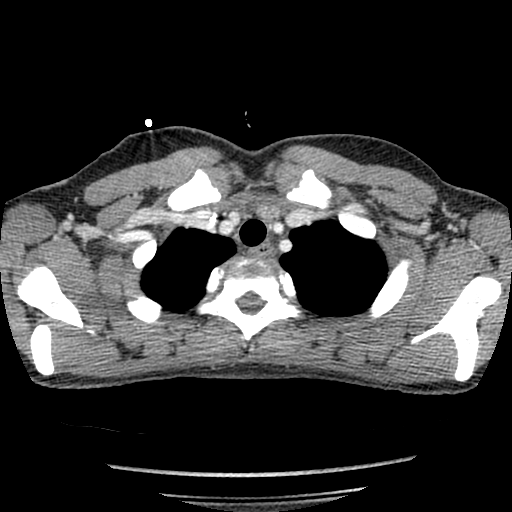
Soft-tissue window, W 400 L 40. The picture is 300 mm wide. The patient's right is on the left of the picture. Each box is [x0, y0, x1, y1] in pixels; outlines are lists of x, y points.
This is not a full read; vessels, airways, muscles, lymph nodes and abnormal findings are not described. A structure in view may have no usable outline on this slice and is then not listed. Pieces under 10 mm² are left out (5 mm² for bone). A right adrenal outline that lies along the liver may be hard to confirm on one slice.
Axial CT image, male, 14 years old.
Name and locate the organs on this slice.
- Right lung: outline 179,228 201,230 228,238 234,244 235,250 211,269 198,300 186,309 175,311 147,294 142,286 142,276 147,264
- Spinal canal: outline 247,292 255,292 266,301 264,307 257,313 252,315 245,314 235,302 237,298
- Esophagus: [248, 242, 272, 257]
- Left lung: outline 317,222 336,222 350,234 371,241 383,256 385,277 373,300 364,309 347,315 325,315 301,303 294,280 280,259 294,247 290,238 292,231
- Skeleton: outline 42,266 46,267 52,273 61,292 77,310 82,323 81,327 53,318 20,298 18,286 35,268; outline 39,325 44,325 48,328 50,332 51,360 53,364 53,371 50,374 44,374 37,369 31,353 30,338 35,328; outline 142,296 150,299 159,306 157,317 154,321 149,323 136,317 128,307 129,302 136,301; outline 152,241 154,241 156,244 154,254 141,267 136,267 132,260 134,252 148,242; outline 197,169 200,169 205,173 211,185 217,189 220,195 219,200 186,209 179,210 173,208 168,203 168,198 174,190 190,180; outline 258,277 273,277 278,284 279,294 287,300 287,304 294,306 297,315 275,319 246,339 242,337 244,334 241,329 232,321 220,315 200,312 199,309 205,303 213,301 221,293 226,280 232,278 252,280 with a hole 249,289 258,293 267,301 265,306 255,315 242,313 234,302 237,297; [207, 268, 223, 291]; [279, 273, 295, 296]; outline 309,169 313,171 315,177 324,184 330,192 330,195 326,200 325,206 323,208 290,200 287,197 289,192 299,186 299,183 302,179 302,174; outline 346,213 352,213 354,217 369,221 375,227 374,235 372,237 364,237 350,231 343,226 339,220 339,215; outline 403,262 407,262 407,267 405,271 407,281 404,291 398,301 390,309 379,316 375,316 373,314 373,305 376,298 393,271; outline 477,277 488,277 500,283 500,293 493,303 482,309 483,314 476,320 475,325 479,341 473,369 466,379 459,380 455,377 458,363 457,349 449,333 436,332 416,342 412,342 412,340 434,327 448,312 462,290
- Outer skin contour: outline 153,126 192,127 247,148 311,134 372,136 413,153 448,182 498,201 510,214 510,300 489,360 476,383 460,393 444,395 403,393 320,379 182,377 93,389 58,389 38,383 20,355 1,299 1,213 20,194 71,175 127,136